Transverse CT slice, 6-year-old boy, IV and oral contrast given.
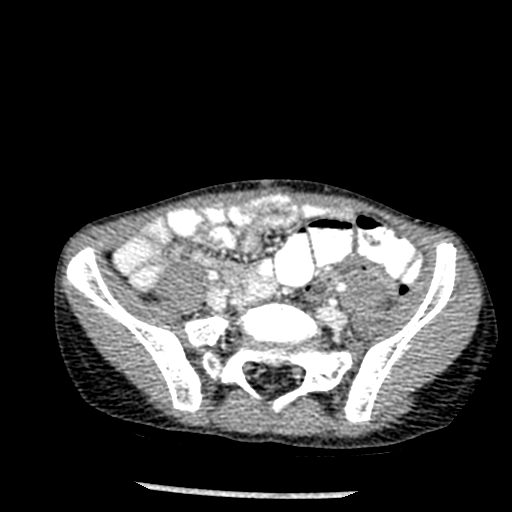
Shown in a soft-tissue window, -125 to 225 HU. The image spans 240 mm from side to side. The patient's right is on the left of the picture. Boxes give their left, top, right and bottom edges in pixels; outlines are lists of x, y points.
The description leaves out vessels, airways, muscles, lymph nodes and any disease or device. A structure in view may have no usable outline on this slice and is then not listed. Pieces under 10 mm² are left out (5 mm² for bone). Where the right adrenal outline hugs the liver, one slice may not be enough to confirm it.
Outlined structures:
| Label | Position |
|---|---|
| Small intestine | outline (266, 194) (285, 194) (303, 203) (356, 211) (352, 217) (318, 214) (282, 227) (265, 228) (261, 231) (259, 247) (248, 253) (192, 243) (197, 251) (244, 264) (275, 281) (278, 290) (266, 299) (241, 306) (232, 305) (230, 288) (219, 272) (192, 259) (179, 258) (171, 262) (146, 292) (131, 285) (114, 266) (112, 255) (116, 248) (151, 219) (172, 208) (233, 204) |
| Large intestine | outline (361, 212) (378, 217) (422, 254) (417, 275) (408, 284) (413, 292) (404, 301) (395, 302) (379, 281) (361, 276) (339, 281) (321, 299) (308, 302) (300, 293) (307, 281) (288, 285) (256, 270) (256, 266) (276, 252) (296, 229) (319, 217) (351, 220) with a hole (353, 250) (383, 265) (358, 255) (344, 257) |
| Bones | outline (88, 247) (93, 250) (97, 268) (111, 296) (136, 319) (165, 329) (177, 338) (185, 358) (200, 382) (201, 401) (194, 411) (174, 407) (162, 372) (145, 346) (125, 325) (93, 303) (91, 298) (68, 279) (66, 272) (69, 263); left=185, top=315, right=227, bottom=346; outline (242, 348) (260, 352) (284, 350) (287, 353) (296, 354) (309, 350) (326, 354) (347, 352) (351, 356) (351, 364) (342, 374) (338, 383) (330, 389) (308, 391) (296, 396) (276, 411) (273, 408) (274, 401) (301, 386) (306, 375) (305, 368) (289, 360) (280, 361) (277, 358) (274, 361) (269, 359) (245, 361) (241, 366) (242, 373) (245, 381) (257, 394) (258, 397) (255, 397) (234, 381) (223, 382) (218, 374) (212, 377) (203, 364) (204, 355) (207, 352) (210, 353) (218, 363) (218, 373) (220, 374) (227, 362); left=241, top=303, right=316, bottom=342; outline (441, 243) (450, 243) (456, 250) (454, 284) (448, 300) (410, 338) (406, 344) (409, 346) (402, 350) (392, 364) (388, 376) (384, 378) (376, 393) (369, 419) (350, 421) (344, 409) (365, 355) (377, 343) (395, 335) (414, 316) (431, 284) (436, 249) |
| Skin surface | outline (262, 178) (303, 179) (338, 186) (412, 216) (441, 224) (458, 234) (468, 245) (491, 296) (496, 336) (476, 384) (444, 425) (413, 439) (382, 447) (306, 449) (241, 443) (155, 429) (106, 415) (80, 396) (60, 355) (53, 315) (55, 269) (66, 241) (79, 228) (103, 216) (209, 185) |